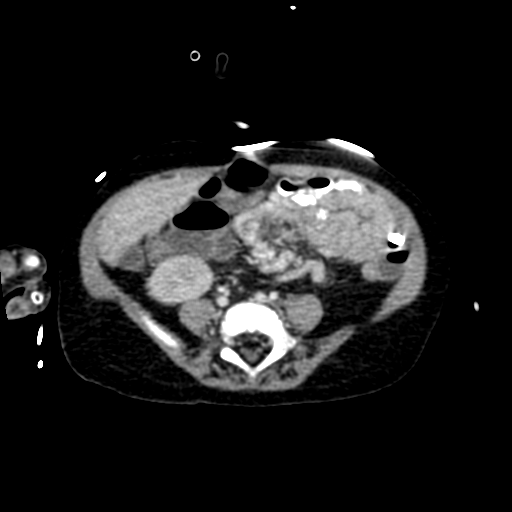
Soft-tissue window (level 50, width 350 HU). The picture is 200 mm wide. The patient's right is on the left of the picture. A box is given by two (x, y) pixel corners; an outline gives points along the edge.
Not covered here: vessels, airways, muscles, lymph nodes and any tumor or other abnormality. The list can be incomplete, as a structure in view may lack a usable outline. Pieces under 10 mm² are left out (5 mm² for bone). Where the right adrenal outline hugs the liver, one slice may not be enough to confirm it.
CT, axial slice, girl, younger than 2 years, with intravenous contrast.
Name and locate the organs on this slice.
| Organ or tissue | Where |
|---|---|
| Liver | outline (196, 174) (208, 176) (190, 195) (129, 246) (112, 266) (101, 259) (96, 248) (98, 227) (106, 213) (123, 194) (156, 180) |
| Large intestine | outline (239, 155) (263, 165) (269, 170) (270, 178) (265, 195) (259, 201) (229, 218) (230, 229) (240, 247) (236, 254) (222, 261) (213, 261) (192, 252) (179, 251) (166, 255) (143, 271) (115, 266) (138, 240); (360, 248)-(411, 281) |
| Right kidney | outline (177, 254) (191, 254) (203, 261) (211, 270) (214, 282) (204, 293) (184, 302) (165, 304) (155, 301) (146, 292) (146, 280) (158, 263) |
| Small intestine | outline (298, 176) (333, 176) (371, 188) (398, 216) (411, 245) (385, 249) (376, 257) (359, 263) (329, 259) (324, 263) (333, 271) (335, 279) (325, 287) (317, 285) (309, 273) (287, 283) (260, 273) (238, 241) (230, 219) (261, 202) (279, 178) |
| Bones | (27, 257)-(37, 265); (32, 291)-(43, 303); outline (147, 320) (165, 333) (174, 341) (175, 344) (168, 344) (160, 338) (150, 328) (146, 322); outline (243, 303) (258, 304) (273, 311) (281, 322) (282, 327) (296, 340) (295, 344) (280, 357) (256, 371) (253, 375) (248, 370) (221, 356) (222, 350) (229, 348) (253, 371) (269, 355) (274, 346) (272, 338) (258, 329) (252, 331) (246, 329) (228, 336) (222, 330) (222, 323) (226, 318) (227, 312) (236, 305) |
| Skin surface | outline (295, 139) (334, 139) (364, 150) (420, 198) (443, 233) (451, 266) (447, 298) (418, 360) (395, 383) (358, 397) (284, 406) (238, 407) (144, 401) (113, 392) (83, 378) (66, 359) (55, 325) (49, 317) (14, 313) (1, 300) (1, 247) (22, 246) (43, 254) (53, 253) (78, 212) (102, 182) (144, 150) (175, 140) (241, 147) |